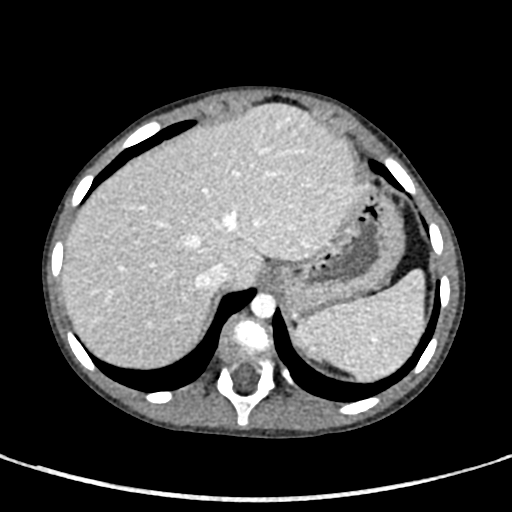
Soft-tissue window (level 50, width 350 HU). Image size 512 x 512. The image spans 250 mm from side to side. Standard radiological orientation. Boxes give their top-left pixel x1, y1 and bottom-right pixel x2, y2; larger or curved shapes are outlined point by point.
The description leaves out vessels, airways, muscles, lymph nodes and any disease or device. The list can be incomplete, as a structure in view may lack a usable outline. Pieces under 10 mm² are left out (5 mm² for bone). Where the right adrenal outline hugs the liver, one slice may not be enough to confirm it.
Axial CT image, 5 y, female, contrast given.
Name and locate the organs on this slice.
Spinal canal at x1=232 y1=363 x2=257 y2=391. Right lung: outline [182, 122, 190, 122, 191, 124, 187, 128, 182, 129, 178, 133, 170, 137, 165, 137, 158, 143, 144, 149, 136, 155, 132, 155, 105, 178, 102, 179, 96, 185, 94, 185, 97, 176, 125, 150, 155, 136, 169, 126, 173, 126, 175, 124, 179, 124]; outline [247, 290, 254, 291, 252, 297, 242, 307, 225, 318, 219, 328, 217, 343, 207, 364, 188, 383, 172, 389, 145, 391, 113, 379, 98, 366, 97, 362, 99, 361, 120, 370, 135, 372, 149, 372, 173, 366, 189, 356, 202, 343, 216, 319, 224, 297]. The left lung is at outline [434, 311, 436, 317, 432, 333, 414, 365, 394, 383, 360, 399, 340, 401, 311, 393, 305, 389, 295, 380, 290, 369, 278, 354, 274, 340, 274, 316, 278, 313, 285, 326, 289, 344, 304, 364, 314, 372, 331, 380, 364, 386, 389, 378, 406, 364, 420, 345]; outline [373, 162, 381, 165, 390, 174, 394, 181, 394, 184, 390, 182, 381, 173, 372, 168, 371, 163]. The heart is at x1=353 y1=159 x2=367 y2=185. The liver is at outline [270, 103, 294, 106, 312, 116, 348, 147, 355, 183, 373, 187, 347, 211, 331, 238, 310, 256, 289, 260, 267, 255, 255, 280, 242, 287, 230, 284, 229, 271, 222, 263, 199, 274, 194, 286, 200, 292, 208, 293, 211, 302, 197, 339, 176, 359, 153, 367, 134, 367, 112, 363, 98, 356, 76, 330, 63, 291, 68, 239, 86, 202, 110, 178, 145, 154, 187, 134]. Spleen: outline [413, 269, 420, 270, 424, 278, 423, 320, 412, 350, 391, 372, 373, 380, 360, 380, 317, 354, 300, 339, 298, 325, 309, 314, 377, 294]. The stomach is at outline [372, 190, 388, 196, 401, 220, 403, 245, 394, 269, 380, 283, 356, 295, 309, 309, 291, 306, 282, 282, 272, 274, 270, 267, 306, 261, 333, 245, 340, 238, 351, 210]. The left adrenal gland is at outline [291, 330, 293, 330, 296, 333, 299, 340, 306, 348, 317, 355, 322, 360, 319, 361, 313, 359, 303, 353, 297, 346, 292, 336]. Bones at x1=51 y1=242 x2=62 y2=275; x1=68 y1=333 x2=93 y2=369; x1=72 y1=176 x2=92 y2=205; x1=123 y1=122 x2=159 y2=147; x1=147 y1=392 x2=171 y2=403; outline [266, 361, 269, 362, 272, 368, 271, 380, 273, 383, 273, 387, 269, 389, 267, 393, 249, 410, 247, 414, 247, 422, 241, 425, 238, 422, 239, 415, 236, 407, 231, 400, 221, 393, 218, 389, 218, 380, 222, 371, 225, 369, 227, 370, 232, 382, 232, 391, 241, 397, 251, 396, 258, 389, 258, 383, 261, 377, 261, 370, 263, 368, 260, 362]; x1=235 y1=320 x2=268 y2=349; x1=283 y1=370 x2=291 y2=382; x1=341 y1=398 x2=378 y2=414; outline [388, 159, 391, 159, 396, 162, 408, 175, 412, 181, 415, 190, 413, 193, 406, 190, 388, 168, 386, 165, 386, 160]; x1=415 y1=339 x2=436 y2=372; x1=430 y1=224 x2=442 y2=253; x1=440 y1=276 x2=449 y2=306. Skin surface: outline [241, 85, 280, 86, 315, 92, 338, 100, 364, 116, 386, 134, 409, 160, 455, 234, 463, 262, 465, 293, 461, 317, 449, 350, 434, 376, 414, 398, 369, 425, 304, 439, 228, 437, 166, 429, 126, 413, 97, 393, 72, 368, 54, 336, 43, 294, 42, 256, 50, 224, 72, 181, 109, 143, 149, 112, 201, 92].